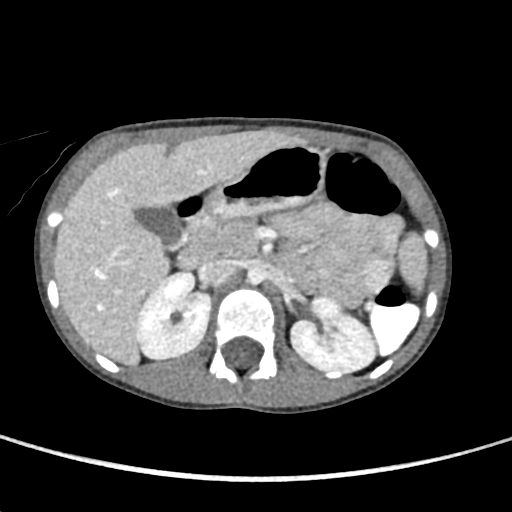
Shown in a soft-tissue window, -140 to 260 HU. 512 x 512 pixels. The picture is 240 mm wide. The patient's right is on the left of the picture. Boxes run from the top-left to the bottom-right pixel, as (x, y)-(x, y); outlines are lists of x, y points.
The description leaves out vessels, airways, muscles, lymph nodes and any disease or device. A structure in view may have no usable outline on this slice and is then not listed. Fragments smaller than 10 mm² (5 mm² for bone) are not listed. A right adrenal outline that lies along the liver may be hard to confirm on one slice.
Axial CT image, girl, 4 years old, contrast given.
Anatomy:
- Liver: outline (254, 130) (288, 134) (308, 141) (266, 149) (255, 155) (237, 174) (192, 193) (132, 207) (132, 221) (157, 238) (160, 253) (169, 262) (169, 268) (146, 293) (135, 317) (134, 338) (139, 361) (134, 365) (124, 365) (97, 350) (72, 325) (62, 305) (56, 280) (60, 227) (79, 185) (101, 164) (128, 148) (145, 144) (163, 144) (171, 148) (202, 137)
- Gallbladder: (132, 206)-(182, 247)
- Right kidney: outline (179, 272) (191, 274) (194, 279) (192, 291) (206, 294) (211, 301) (205, 333) (200, 342) (186, 353) (164, 359) (151, 359) (145, 356) (138, 346) (138, 315) (149, 294) (163, 280)
- Large intestine: outline (184, 228) (187, 231) (186, 243) (177, 251) (169, 251) (169, 249) (177, 247) (182, 242) (184, 236); (175, 195)-(202, 220); outline (336, 150) (359, 150) (381, 164) (402, 191) (401, 207) (385, 217) (360, 217) (347, 215) (329, 203) (323, 191) (324, 176) (327, 158); outline (395, 280) (405, 286) (409, 297) (418, 305) (420, 312) (415, 326) (402, 344) (393, 352) (382, 356) (378, 351) (376, 340) (370, 328) (364, 302) (378, 288)
- Duodenum: (176, 212)-(223, 270); outline (281, 254) (294, 254) (298, 256) (316, 275) (316, 288) (312, 293) (310, 294) (303, 291) (293, 279) (272, 263) (271, 258) (273, 256)
- Stomach: outline (286, 146) (309, 146) (322, 153) (322, 182) (314, 200) (291, 210) (230, 219) (221, 219) (209, 209) (204, 209) (207, 195) (240, 175) (258, 155)
- Pancreas: (222, 219)-(258, 257)
- Spinal canal: (230, 342)-(256, 367)
- Small intestine: outline (317, 203) (328, 204) (351, 218) (384, 219) (399, 215) (403, 219) (404, 227) (397, 241) (390, 278) (370, 291) (355, 308) (345, 307) (332, 295) (319, 295) (318, 274) (305, 259) (292, 251) (276, 250) (278, 231) (268, 217) (302, 210)
- Left kidney: outline (321, 297) (333, 298) (347, 314) (367, 327) (375, 347) (375, 357) (367, 365) (348, 372) (321, 370) (310, 365) (295, 351) (290, 340) (290, 331) (294, 323) (301, 320) (313, 322) (322, 337) (328, 337) (335, 331) (332, 325) (310, 309) (312, 301)
- Spleen: (398, 230)-(427, 286)
- Bones: (48, 213)-(62, 226); (48, 281)-(58, 307); (96, 354)-(118, 372); outline (237, 290) (260, 293) (271, 306) (273, 314) (271, 328) (274, 335) (272, 353) (276, 367) (273, 376) (251, 377) (260, 368) (259, 363) (265, 349) (258, 340) (244, 334) (230, 338) (219, 349) (225, 366) (233, 372) (236, 380) (231, 382) (224, 377) (218, 378) (210, 371) (217, 348) (216, 332) (219, 329) (220, 305) (229, 294); (326, 371)-(342, 378); (370, 360)-(392, 378); (425, 230)-(437, 246); (426, 292)-(436, 316)
- Skin surface: outline (207, 116) (297, 118) (354, 126) (388, 138) (415, 164) (433, 192) (447, 225) (451, 245) (451, 282) (445, 313) (434, 338) (419, 359) (397, 379) (354, 401) (308, 413) (188, 410) (144, 399) (104, 381) (84, 367) (62, 342) (42, 305) (34, 269) (36, 219) (54, 175) (81, 144) (110, 128) (159, 119)